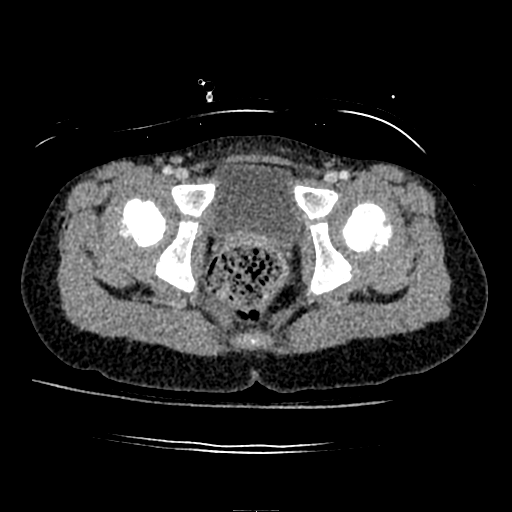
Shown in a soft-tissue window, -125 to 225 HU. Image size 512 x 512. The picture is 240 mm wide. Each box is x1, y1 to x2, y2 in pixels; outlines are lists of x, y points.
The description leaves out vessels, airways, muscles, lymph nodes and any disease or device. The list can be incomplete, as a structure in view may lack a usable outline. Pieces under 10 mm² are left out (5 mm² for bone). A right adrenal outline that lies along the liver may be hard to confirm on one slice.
Pediatric CT, axial slice, girl aged 3, contrast-enhanced.
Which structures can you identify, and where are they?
| Label | Position |
|---|---|
| Right femoral head | x1=120 y1=198 x2=164 y2=246 |
| Rectum | outline [247, 240, 264, 242, 274, 247, 283, 257, 287, 269, 285, 283, 261, 316, 252, 322, 238, 318, 209, 291, 205, 280, 207, 264, 217, 251, 235, 242] |
| Urinary bladder | outline [224, 165, 275, 168, 292, 175, 292, 201, 300, 223, 297, 237, 292, 243, 276, 245, 254, 235, 215, 237, 210, 233, 209, 217, 218, 191, 214, 172] |
| Uterus and cervix | x1=226 y1=236 x2=255 y2=242 |
| Left femoral head | x1=343 y1=204 x2=392 y2=251 |
| Other bones | outline [183, 222, 194, 222, 197, 225, 189, 256, 191, 275, 194, 282, 192, 289, 189, 291, 181, 289, 166, 281, 156, 272, 156, 266, 161, 255, 175, 239, 179, 226]; x1=172 y1=184 x2=214 y2=215; x1=295 y1=186 x2=337 y2=218; x1=311 y1=222 x2=350 y2=293 |
| Outer skin contour | outline [246, 134, 283, 136, 344, 156, 390, 162, 431, 181, 453, 208, 486, 278, 485, 311, 468, 342, 447, 360, 420, 373, 366, 388, 301, 395, 280, 395, 263, 389, 222, 396, 150, 392, 117, 385, 59, 359, 41, 340, 28, 317, 21, 294, 21, 274, 32, 238, 60, 189, 80, 173, 110, 160, 174, 150, 221, 136] |